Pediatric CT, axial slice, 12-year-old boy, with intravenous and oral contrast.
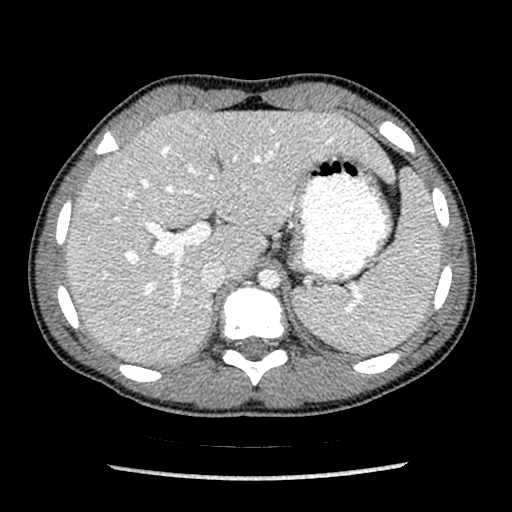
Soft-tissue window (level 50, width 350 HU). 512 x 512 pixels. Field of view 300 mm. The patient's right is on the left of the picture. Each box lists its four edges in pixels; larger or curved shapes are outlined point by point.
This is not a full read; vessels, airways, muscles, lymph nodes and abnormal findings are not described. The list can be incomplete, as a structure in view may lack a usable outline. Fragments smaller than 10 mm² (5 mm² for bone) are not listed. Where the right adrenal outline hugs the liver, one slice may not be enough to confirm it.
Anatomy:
[{"structure": "liver", "location": ["outline (185, 109) (219, 112) (329, 111) (341, 114) (382, 148) (395, 172) (395, 182) (387, 183) (370, 166) (350, 155) (335, 152) (324, 155) (298, 179) (285, 225) (265, 235) (266, 249) (254, 264) (238, 274) (230, 271) (220, 259) (212, 259) (202, 266) (199, 278) (212, 295) (212, 321) (197, 352) (170, 365) (138, 365) (102, 346) (82, 321) (67, 274) (70, 228) (78, 197) (97, 162) (106, 154) (124, 148) (156, 118)"]},
{"structure": "spinal canal", "location": ["left=241, top=336, right=267, bottom=358"]},
{"structure": "stomach", "location": ["outline (330, 154) (348, 156) (369, 168) (388, 201) (392, 216) (391, 233) (375, 263) (343, 282) (319, 281) (290, 269) (286, 264) (299, 181)"]},
{"structure": "spleen", "location": ["outline (403, 166) (409, 166) (425, 183) (441, 233) (441, 258) (432, 298) (414, 332) (399, 345) (371, 355) (336, 349) (313, 334) (298, 317) (291, 303) (292, 290) (300, 285) (344, 285) (377, 264) (381, 253) (396, 237) (401, 212) (399, 171)"]},
{"structure": "bones", "location": ["left=56, top=202, right=70, bottom=243", "outline (61, 286) (66, 290) (73, 304) (77, 315) (77, 327) (74, 327) (68, 321) (59, 304) (57, 294)", "left=96, top=132, right=117, bottom=153", "left=120, top=365, right=160, bottom=382", "outline (228, 350) (233, 350) (237, 352) (244, 359) (251, 362) (261, 361) (276, 350) (282, 350) (285, 353) (287, 359) (282, 364) (271, 367) (266, 370) (261, 375) (257, 383) (253, 384) (249, 376) (241, 368) (224, 361) (223, 357)", "left=224, top=290, right=283, bottom=339", "outline (389, 353) (395, 353) (398, 355) (398, 357) (388, 368) (381, 372) (368, 374) (357, 371) (354, 368) (354, 366) (360, 362)", "outline (385, 122) (390, 122) (397, 126) (409, 137) (414, 147) (414, 150) (412, 152) (399, 147) (380, 132) (380, 127)", "left=432, top=188, right=449, bottom=225", "outline (447, 266) (451, 271) (451, 281) (449, 289) (441, 306) (436, 308) (434, 303) (435, 292) (441, 274) (444, 268)"]},
{"structure": "skin surface", "location": ["outline (302, 72) (341, 76) (388, 100) (415, 125) (451, 175) (469, 218) (477, 264) (471, 314) (451, 351) (421, 377) (377, 399) (342, 411) (302, 417) (194, 417) (159, 411) (132, 401) (64, 364) (46, 343) (32, 311) (28, 254) (44, 197) (69, 156) (115, 106) (139, 88) (160, 78) (179, 74) (212, 74) (258, 79)"]}]